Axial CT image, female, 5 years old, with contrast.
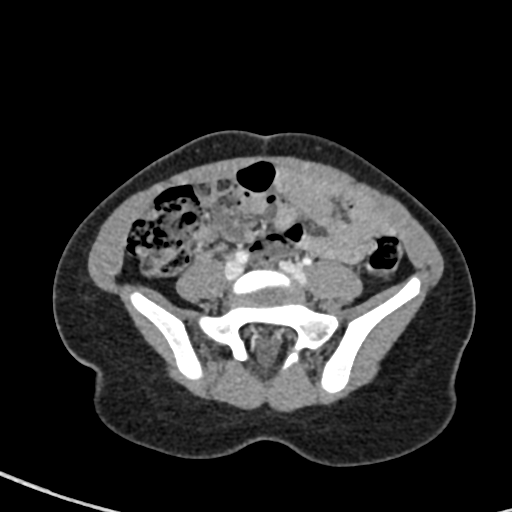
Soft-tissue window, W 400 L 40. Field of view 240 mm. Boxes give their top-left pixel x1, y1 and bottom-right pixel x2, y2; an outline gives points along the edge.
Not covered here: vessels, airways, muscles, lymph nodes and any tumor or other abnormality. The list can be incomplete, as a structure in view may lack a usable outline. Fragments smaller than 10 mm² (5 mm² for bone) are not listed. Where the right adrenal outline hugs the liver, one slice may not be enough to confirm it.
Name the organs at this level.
Large intestine and small intestine.
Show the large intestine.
Outline [182, 182, 198, 184, 204, 199, 204, 220, 195, 239, 193, 257, 186, 267, 174, 275, 150, 278, 143, 273, 140, 262, 125, 251, 124, 237, 132, 220, 159, 191]; outline [385, 235, 392, 235, 399, 239, 403, 247, 402, 257, 397, 268, 390, 275, 385, 277, 371, 277, 368, 274, 366, 267, 366, 259, 370, 243, 374, 239].
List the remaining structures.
- Small intestine: outline [259, 159, 284, 162, 364, 192, 388, 214, 395, 231, 372, 237, 364, 256, 355, 266, 306, 254, 250, 265, 248, 248, 242, 242, 233, 244, 225, 253, 200, 247, 196, 242, 207, 217, 206, 197, 200, 181, 228, 174]
- Skeleton: outline [136, 292, 177, 318, 182, 323, 191, 348, 199, 363, 201, 370, 199, 377, 194, 379, 190, 378, 179, 369, 174, 352, 163, 333, 132, 303, 131, 296]; outline [291, 304, 303, 306, 319, 314, 333, 316, 337, 321, 337, 326, 317, 347, 302, 347, 297, 350, 295, 346, 298, 332, 293, 327, 272, 322, 248, 321, 242, 324, 237, 331, 246, 354, 245, 359, 239, 360, 234, 356, 228, 344, 214, 339, 204, 331, 200, 324, 200, 320, 204, 317, 219, 318, 236, 308, 272, 308]; outline [258, 270, 265, 270, 268, 272, 280, 274, 284, 276, 288, 280, 288, 282, 286, 284, 279, 283, 275, 285, 266, 285, 255, 290, 242, 293, 237, 293, 234, 290, 234, 285, 240, 277, 249, 272]; x1=284 y1=352 x2=297 y2=367; outline [412, 278, 416, 278, 419, 281, 419, 291, 384, 316, 368, 332, 356, 352, 345, 385, 335, 392, 326, 390, 322, 386, 324, 368, 338, 348, 350, 322, 393, 297]
- Outer skin contour: outline [227, 130, 298, 132, 337, 142, 406, 189, 437, 217, 457, 243, 473, 285, 474, 321, 459, 367, 453, 414, 445, 428, 425, 445, 393, 459, 357, 466, 316, 463, 274, 443, 257, 443, 215, 458, 187, 459, 129, 441, 108, 428, 99, 417, 94, 404, 92, 379, 65, 346, 54, 318, 53, 286, 62, 253, 88, 214, 141, 169, 191, 140]